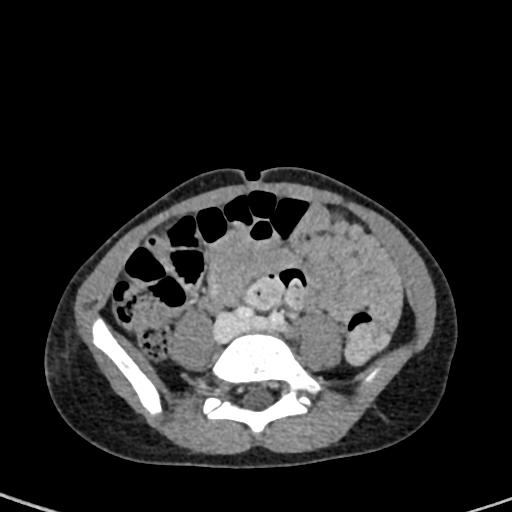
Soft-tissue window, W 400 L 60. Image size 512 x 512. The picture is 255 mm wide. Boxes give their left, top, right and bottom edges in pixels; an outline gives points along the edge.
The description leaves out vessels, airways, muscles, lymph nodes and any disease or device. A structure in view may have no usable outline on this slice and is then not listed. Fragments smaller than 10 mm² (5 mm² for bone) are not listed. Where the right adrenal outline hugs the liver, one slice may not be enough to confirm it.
Transverse CT slice, boy aged 5, contrast given.
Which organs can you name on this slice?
Large intestine and small intestine.
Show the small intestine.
Outline (253, 189) (323, 204) (372, 233) (391, 258) (401, 283) (402, 305) (395, 328) (393, 330) (376, 319) (370, 305) (353, 310) (345, 323) (337, 323) (327, 314) (306, 310) (309, 276) (296, 265) (263, 273) (250, 281) (241, 291) (242, 303) (239, 305) (215, 315) (200, 310) (198, 301) (207, 293) (209, 285) (203, 279) (195, 296) (189, 298) (181, 281) (164, 265) (169, 253) (165, 230) (185, 214) (222, 204).
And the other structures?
- Large intestine: outline (151, 234) (165, 240) (167, 254) (162, 266) (184, 288) (188, 303) (175, 327) (169, 356) (160, 362) (146, 356) (134, 338) (118, 324) (111, 302) (114, 282) (128, 255); left=242, top=268, right=307, bottom=311; left=344, top=307, right=391, bottom=365
- Skeleton: outline (98, 319) (103, 322) (112, 337) (151, 382) (159, 398) (160, 411) (151, 413) (142, 404) (130, 381) (114, 361) (93, 342) (93, 326); outline (254, 334) (269, 335) (281, 340) (302, 369) (319, 386) (315, 391) (306, 388) (294, 391) (298, 400) (301, 397) (308, 399) (308, 404) (302, 404) (305, 412) (271, 420) (258, 432) (245, 422) (226, 418) (211, 419) (203, 409) (206, 400) (213, 397) (221, 405) (228, 402) (239, 409) (261, 412) (291, 391) (290, 384) (281, 379) (232, 382) (214, 372) (216, 362) (235, 339); left=367, top=371, right=375, bottom=380
- Outer skin contour: outline (280, 167) (319, 172) (376, 201) (415, 233) (441, 268) (453, 297) (457, 336) (445, 389) (433, 413) (412, 434) (383, 449) (284, 467) (215, 468) (148, 464) (118, 457) (84, 439) (57, 410) (48, 390) (44, 369) (50, 324) (71, 278) (126, 222) (186, 180) (218, 169) (256, 175)